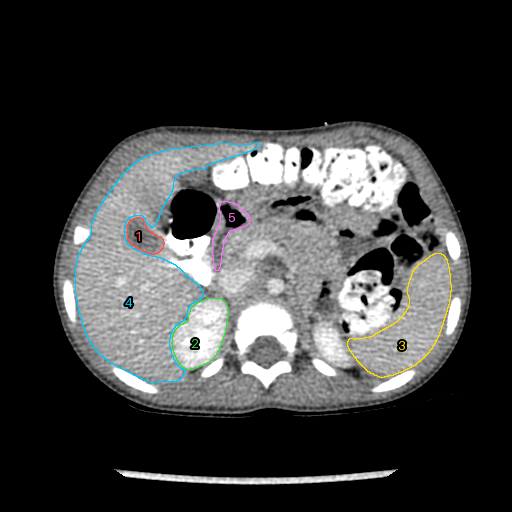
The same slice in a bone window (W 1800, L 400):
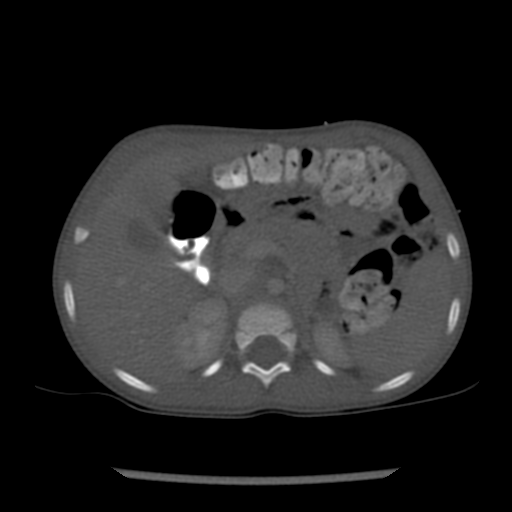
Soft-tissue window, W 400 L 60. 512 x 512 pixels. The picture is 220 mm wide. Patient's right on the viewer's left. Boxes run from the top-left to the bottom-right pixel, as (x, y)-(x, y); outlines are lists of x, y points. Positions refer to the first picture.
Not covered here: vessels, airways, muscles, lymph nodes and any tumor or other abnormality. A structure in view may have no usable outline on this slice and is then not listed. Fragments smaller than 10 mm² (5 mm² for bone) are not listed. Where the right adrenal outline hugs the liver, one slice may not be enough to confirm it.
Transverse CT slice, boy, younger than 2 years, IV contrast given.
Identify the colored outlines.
1: gallbladder
2: right kidney
3: spleen
4: liver
5: duodenum
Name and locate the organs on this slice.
| Label | Position |
|---|---|
| Liver | outline (217, 143) (259, 143) (260, 146) (212, 163) (204, 169) (180, 173) (153, 227) (141, 215) (134, 215) (125, 223) (125, 239) (130, 246) (175, 264) (203, 292) (202, 297) (190, 305) (186, 317) (175, 326) (169, 339) (173, 358) (185, 370) (184, 374) (173, 382) (150, 382) (109, 362) (90, 343) (76, 302) (77, 257) (90, 235) (96, 211) (131, 165) (144, 156) (163, 150) |
| Gallbladder | outline (136, 217) (142, 218) (146, 227) (151, 232) (160, 236) (163, 239) (163, 248) (159, 252) (154, 254) (145, 252) (133, 246) (128, 241) (127, 224) (131, 219) |
| Large intestine | outline (263, 140) (285, 147) (307, 144) (322, 149) (329, 145) (363, 147) (377, 144) (395, 154) (407, 167) (407, 175) (395, 193) (394, 202) (405, 225) (428, 252) (409, 272) (404, 286) (406, 305) (395, 319) (367, 335) (344, 336) (340, 333) (336, 296) (347, 266) (337, 250) (336, 232) (350, 226) (366, 236) (380, 218) (376, 213) (354, 209) (344, 200) (334, 206) (324, 205) (319, 187) (305, 181) (279, 186) (250, 184) (245, 189) (217, 198) (218, 219) (210, 239) (211, 264) (217, 277) (215, 292) (207, 292) (179, 265) (159, 255) (166, 242) (155, 228) (178, 180) (185, 174) (202, 172) (215, 164) (260, 150) |
| Right kidney | outline (207, 298) (221, 298) (227, 305) (228, 317) (223, 340) (212, 360) (198, 367) (186, 369) (180, 365) (174, 355) (171, 343) (172, 335) (174, 330) (188, 319) (190, 308) (195, 303) |
| Duodenum | outline (221, 201) (228, 201) (237, 204) (249, 215) (250, 220) (247, 225) (238, 229) (231, 230) (227, 234) (223, 244) (220, 267) (218, 270) (215, 270) (212, 255) (212, 239) (220, 221) (219, 205) |
| Pancreas | outline (251, 225) (264, 225) (269, 227) (271, 229) (272, 236) (257, 237) (250, 240) (247, 243) (244, 250) (246, 257) (245, 259) (228, 254) (225, 251) (225, 245) (230, 236) |
| Small intestine | outline (301, 183) (315, 186) (325, 207) (333, 208) (344, 202) (355, 212) (377, 216) (367, 233) (350, 224) (341, 225) (334, 231) (335, 252) (344, 267) (333, 297) (338, 312) (335, 321) (321, 319) (318, 311) (302, 305) (293, 258) (274, 237) (274, 228) (268, 223) (254, 223) (243, 206) (226, 197) (252, 186) (279, 188); outline (407, 180) (414, 180) (420, 185) (433, 208) (444, 238) (444, 248) (440, 251) (430, 252) (427, 246) (404, 221) (397, 207) (396, 194) |
| Spinal canal | outline (263, 336) (270, 336) (275, 338) (281, 347) (281, 354) (279, 358) (269, 366) (264, 366) (257, 362) (253, 357) (251, 351) (254, 342) (258, 338) |
| Left adrenal gland | (302, 310)-(320, 328) |
| Left kidney | outline (320, 321) (329, 321) (335, 326) (343, 349) (354, 360) (354, 363) (350, 367) (341, 367) (334, 365) (324, 359) (318, 351) (313, 338) (312, 328) (317, 322) |
| Spleen | outline (434, 253) (441, 253) (447, 259) (451, 284) (449, 304) (434, 345) (420, 361) (401, 372) (384, 377) (370, 373) (349, 350) (348, 339) (371, 336) (395, 322) (408, 307) (407, 286) (412, 271) |
| Bones | (63, 280)-(75, 321); (74, 226)-(89, 243); (113, 367)-(157, 393); (202, 358)-(222, 377); outline (260, 302) (279, 306) (289, 314) (292, 326) (288, 331) (295, 332) (296, 334) (293, 347) (294, 350) (290, 355) (285, 346) (273, 335) (257, 336) (242, 354) (239, 353) (239, 348) (235, 339) (235, 333) (238, 329) (238, 318) (243, 310); outline (247, 361) (252, 361) (264, 369) (270, 368) (279, 361) (286, 361) (291, 369) (288, 372) (280, 373) (267, 386) (265, 386) (253, 374) (244, 373) (242, 371) (241, 368) (243, 364); (313, 359)-(335, 375); (373, 370)-(414, 392); (446, 232)-(460, 259); (446, 297)-(460, 334) |
| Skin surface | outline (343, 121) (387, 126) (415, 142) (436, 171) (459, 218) (470, 261) (469, 306) (459, 338) (440, 368) (416, 390) (389, 403) (310, 416) (273, 412) (238, 417) (171, 415) (134, 403) (102, 383) (82, 362) (66, 336) (55, 302) (53, 269) (68, 215) (85, 184) (108, 153) (132, 134) (157, 126) (294, 129) |